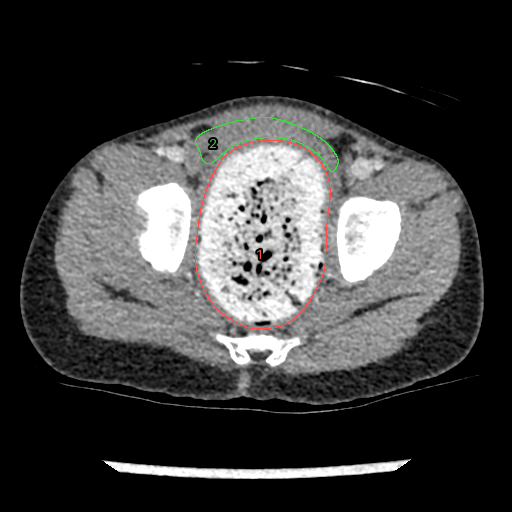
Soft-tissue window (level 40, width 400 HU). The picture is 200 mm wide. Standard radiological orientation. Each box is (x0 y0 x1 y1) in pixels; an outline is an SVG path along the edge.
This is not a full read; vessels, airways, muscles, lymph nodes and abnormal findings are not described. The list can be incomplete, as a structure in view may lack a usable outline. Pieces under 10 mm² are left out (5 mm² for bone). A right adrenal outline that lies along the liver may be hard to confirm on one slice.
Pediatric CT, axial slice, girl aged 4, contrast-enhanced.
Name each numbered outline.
1: rectum
2: urinary bladder
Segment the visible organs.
[{"structure": "urinary bladder", "location": ["outline M255 117L284 120L317 135L336 154L338 159L336 168L330 171L315 152L301 143L277 137L242 141L230 147L211 163H205L202 160L195 143L199 134L228 122Z"]},
{"structure": "rectum", "location": ["outline M257 140H282L307 149L321 162L330 188L325 266L321 279L306 306L294 319L271 328L246 327L222 314L206 295L195 265L200 208L210 178L227 153Z"]},
{"structure": "bones", "location": ["outline M169 183H176L183 189L191 208L185 251L173 272L166 269L157 270L143 257L139 237L147 229L148 214L137 204L138 196L142 192Z", "outline M218 334L229 338H245L250 335H265L272 336L278 340L284 341L297 338L299 343L291 347L288 350L284 360L278 364L271 365L266 361L273 352L269 348L246 349L245 351L249 357V360L245 363L239 364L232 358L226 345L216 338Z", "outline M357 197L395 203L400 213V231L390 256L365 278L350 282L341 272L336 234L341 207L349 199Z"]},
{"structure": "skin surface", "location": ["outline M257 95L290 97L323 106L431 158L452 176L473 216L483 273L482 317L475 341L467 354L447 372L400 391L328 405L178 398L80 381L49 366L34 348L24 326L20 284L24 261L40 216L63 177L88 152L117 136L213 104Z"]}]